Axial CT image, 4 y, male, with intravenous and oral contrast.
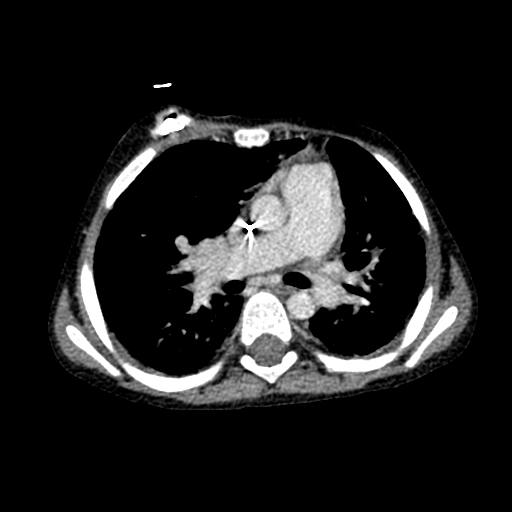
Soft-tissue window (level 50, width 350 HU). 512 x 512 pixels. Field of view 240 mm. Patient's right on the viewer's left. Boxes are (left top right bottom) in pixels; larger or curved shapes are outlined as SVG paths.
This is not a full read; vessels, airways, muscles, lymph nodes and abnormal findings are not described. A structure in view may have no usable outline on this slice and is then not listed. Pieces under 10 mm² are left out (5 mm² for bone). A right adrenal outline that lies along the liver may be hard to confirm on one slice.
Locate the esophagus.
At (273 283 296 297).
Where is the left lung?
At (313 325 343 347); outline M335 138L353 143L385 171L403 195L409 207L408 217L417 224L415 234L423 243L424 277L415 296V304L402 317L400 326L390 338L366 353L354 350L350 339L357 333L348 327L355 323L363 310L372 315L378 312L382 301L374 297V289L381 291L385 282L379 281L373 272L387 247L382 244L380 236L371 242L372 233L368 231L359 251L367 254L369 259L359 268L351 269L346 265L347 254L355 248L343 247L348 208L342 197L338 171L328 151L329 142Z.
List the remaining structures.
Vertebral canal: (250 334 284 365)
Right lung: outline M193 142H215L244 150L249 154L247 158L252 162L251 168L259 173L253 183L241 189V195L235 202L237 212L225 228L208 231L193 242L180 229L171 232L172 244L179 257L173 263H163L161 271L165 276L177 277L175 285L164 288L166 291L182 290L188 294L189 306L182 313L190 317L199 316L209 313L220 300L236 298L240 302L234 325L210 360L195 371L173 374L152 363L154 355L145 341L153 334L152 331L146 333L141 342L125 343L119 337L106 318L104 304L98 294L94 265L104 224L119 198L166 151Z with a hole M168 318H172L175 324L162 331L157 330Z
Bone: outline M67 326H73L77 329L90 345L119 373L117 375L112 374L98 360L75 344L68 335L66 330Z; outline M85 265L91 273L95 294L98 301L105 330L111 344V349L102 341L96 332L89 318L83 301L81 293V275L82 269Z; outline M150 148L154 151L152 157L115 198L112 203L109 206H107V196L116 179L137 157Z; outline M124 364H127L147 374L178 379L199 374L218 365L219 367L212 377L203 383L183 390L164 391L153 388L136 379L127 371Z; (235 129 268 145); outline M289 352H293L296 355L295 360L271 382L265 377L245 367L241 362L244 356H248L258 366L270 368L280 364L284 356Z; (242 292 291 344); outline M391 353H396L391 360L378 368L366 371L334 370L329 368L319 357V355L321 354L341 360H370Z; outline M376 154L386 159L396 168L412 187L422 205L427 220V229L423 226L414 213L410 203L398 184L386 168L377 159Z; outline M429 288H431L432 294L431 303L423 325L415 338L407 345L402 347L401 346L405 337L408 324L420 300Z; outline M452 306L455 307L457 310L454 320L423 349L413 365H406V363L426 339L445 311Z
Body surface (skin): outline M167 105L218 115L328 117L371 128L393 142L430 194L475 286V327L461 353L422 377L388 389L309 403L216 411L166 409L129 401L70 373L52 349L48 316L80 215L102 167L123 134L147 113Z